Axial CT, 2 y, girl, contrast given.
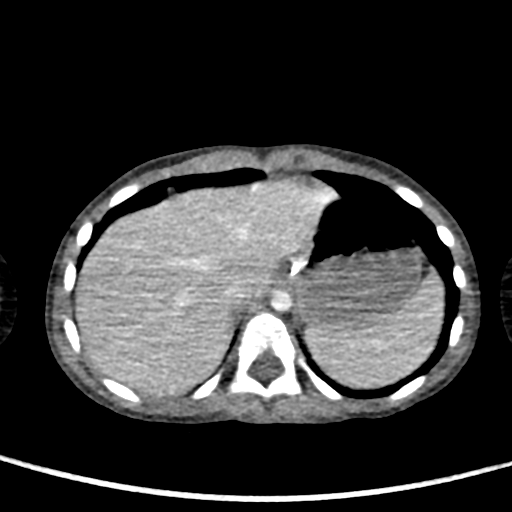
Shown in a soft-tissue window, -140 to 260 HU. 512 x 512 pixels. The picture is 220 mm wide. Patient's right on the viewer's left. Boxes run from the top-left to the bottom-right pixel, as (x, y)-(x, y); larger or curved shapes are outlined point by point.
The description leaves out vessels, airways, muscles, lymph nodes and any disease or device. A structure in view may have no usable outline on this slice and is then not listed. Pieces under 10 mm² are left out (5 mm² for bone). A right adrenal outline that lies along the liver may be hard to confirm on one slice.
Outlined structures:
[{"structure": "liver", "location": ["outline (298, 177) (321, 182) (335, 190) (337, 196) (321, 210) (310, 252) (295, 251) (280, 257) (266, 284) (235, 307) (225, 354) (208, 377) (183, 395) (166, 397) (136, 391) (92, 366) (80, 334) (75, 305) (76, 287) (88, 256) (114, 222) (191, 191) (226, 189)"], "area": "about 63.5 cm² on this slice"},
{"structure": "right lung", "location": ["outline (158, 183) (165, 183) (166, 185) (159, 192) (159, 198) (157, 200) (153, 200) (143, 205) (139, 205) (134, 209) (124, 211) (111, 217) (107, 220) (99, 232) (95, 234) (95, 229) (105, 220) (107, 214) (112, 209) (135, 196) (139, 192) (145, 190) (149, 186) (153, 186)", "outline (236, 170) (251, 171) (255, 175) (248, 181) (241, 181) (236, 183) (196, 181) (190, 185) (177, 185) (171, 182) (173, 179) (181, 178) (183, 176) (223, 174) (225, 172) (233, 172)"], "area": "about 2.8 cm² on this slice"},
{"structure": "spinal canal", "location": ["(251, 353)-(282, 381)"]},
{"structure": "esophagus", "location": ["(278, 253)-(307, 278)"], "area": "about 1.1 cm² on this slice"},
{"structure": "stomach", "location": ["outline (338, 199) (371, 209) (401, 227) (418, 248) (422, 275) (409, 300) (384, 319) (352, 329) (328, 330) (302, 321) (297, 306) (297, 283) (308, 270) (322, 212) (330, 202)"], "area": "about 22.4 cm² on this slice"},
{"structure": "spleen", "location": ["outline (431, 273) (436, 273) (443, 285) (442, 320) (433, 347) (415, 369) (396, 381) (374, 388) (347, 386) (325, 373) (306, 340) (306, 328) (343, 332) (378, 324) (404, 307)"], "area": "about 15.0 cm² on this slice"},
{"structure": "skeleton", "location": ["(64, 262)-(75, 290)", "(64, 319)-(79, 351)", "(77, 222)-(91, 246)", "(103, 379)-(138, 402)", "(109, 185)-(137, 206)", "(193, 374)-(219, 398)", "outline (262, 313) (271, 314) (279, 319) (290, 337) (294, 350) (294, 377) (300, 390) (298, 393) (281, 392) (266, 397) (252, 391) (233, 392) (231, 390) (231, 386) (236, 380) (240, 360) (239, 348) (244, 332) (248, 323) with a hole (268, 346) (282, 361) (285, 372) (265, 388) (246, 372) (250, 364)", "outline (300, 359) (317, 377) (334, 390) (340, 397) (338, 399) (332, 399) (322, 393) (316, 387) (308, 372) (299, 362)", "(391, 376)-(424, 399)", "(396, 187)-(422, 207)", "(437, 225)-(454, 246)", "(450, 316)-(462, 345)", "(453, 266)-(465, 287)"]},
{"structure": "outer skin contour", "location": ["outline (1, 260) (5, 263) (12, 274) (17, 293) (17, 310) (13, 325) (9, 332) (1, 340) (1, 334) (6, 329) (9, 323) (13, 305) (10, 280) (5, 269) (1, 265)", "outline (282, 143) (312, 143) (363, 154) (393, 166) (419, 184) (448, 212) (461, 230) (489, 293) (510, 264) (501, 289) (501, 306) (510, 333) (494, 310) (489, 308) (469, 357) (445, 386) (402, 411) (378, 418) (310, 426) (182, 425) (133, 419) (88, 397) (56, 361) (44, 322) (50, 270) (74, 220) (113, 182) (156, 158) (215, 145)"]}]